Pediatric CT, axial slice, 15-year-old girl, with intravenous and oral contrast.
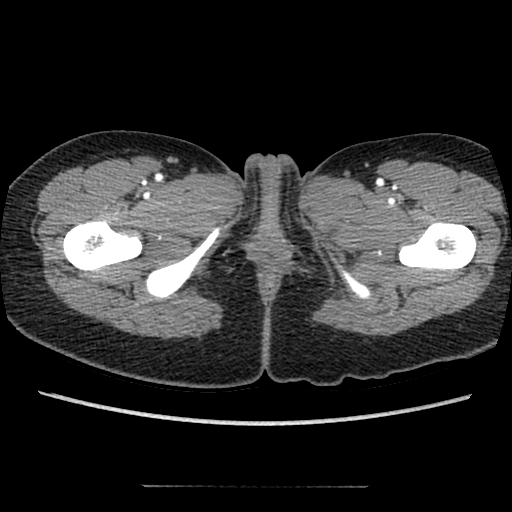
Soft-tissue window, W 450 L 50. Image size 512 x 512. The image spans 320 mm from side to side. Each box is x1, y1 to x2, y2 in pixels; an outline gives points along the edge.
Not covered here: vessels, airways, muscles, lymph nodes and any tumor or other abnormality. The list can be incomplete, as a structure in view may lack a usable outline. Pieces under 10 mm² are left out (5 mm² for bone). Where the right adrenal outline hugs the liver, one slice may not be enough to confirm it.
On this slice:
| Label | Position |
|---|---|
| Upper right femur | outline [103, 221, 117, 234, 136, 238, 140, 243, 138, 254, 131, 258, 90, 269, 76, 267, 67, 259, 64, 253, 63, 243, 66, 234, 78, 226] |
| Upper left femur | outline [434, 222, 455, 223, 467, 226, 470, 229, 475, 239, 475, 251, 467, 264, 459, 268, 447, 268, 405, 265, 400, 261, 400, 248, 415, 244] |
| Remaining bones | outline [215, 229, 218, 231, 217, 236, 198, 260, 189, 276, 177, 289, 165, 297, 153, 295, 148, 290, 146, 283, 152, 272, 179, 262, 187, 257, 199, 247]; x1=345 y1=274 x2=368 y2=297 |
| Body surface (skin) | outline [106, 130, 150, 132, 185, 140, 207, 150, 232, 168, 239, 168, 257, 154, 281, 154, 309, 169, 348, 146, 408, 134, 451, 134, 478, 143, 493, 162, 510, 214, 510, 298, 494, 343, 472, 357, 378, 380, 349, 379, 335, 385, 316, 386, 263, 378, 224, 389, 191, 389, 109, 373, 32, 341, 13, 325, 1, 297, 1, 214, 8, 193, 29, 166, 56, 146, 78, 136] |